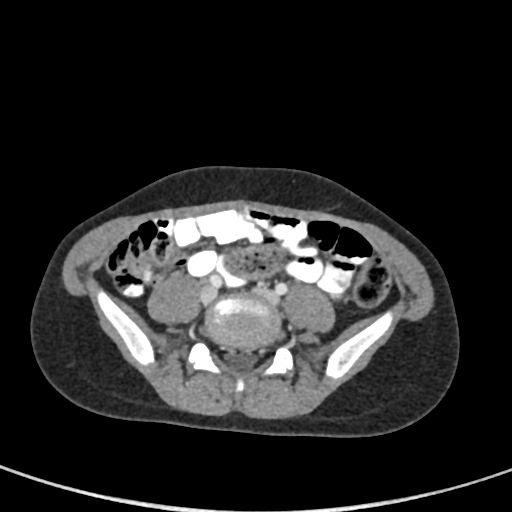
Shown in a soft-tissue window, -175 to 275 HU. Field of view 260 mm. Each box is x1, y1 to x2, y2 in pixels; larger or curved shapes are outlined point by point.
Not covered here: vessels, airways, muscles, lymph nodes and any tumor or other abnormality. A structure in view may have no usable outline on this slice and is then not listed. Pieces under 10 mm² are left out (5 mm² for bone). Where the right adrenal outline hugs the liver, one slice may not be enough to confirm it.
CT, axial slice, 6-year-old female, contrast given.
Outlined structures:
- Large bowel: outline [146, 219, 153, 220, 160, 231, 170, 235, 176, 245, 189, 254, 189, 259, 184, 266, 171, 270, 151, 264, 144, 265, 140, 275, 145, 290, 140, 295, 128, 297, 115, 288, 104, 263, 119, 241]; x1=222 y1=236 x2=293 y2=280; x1=351 y1=254 x2=392 y2=308; area 18.8 cm²
- Small bowel: outline [246, 205, 303, 220, 330, 220, 348, 226, 363, 234, 375, 253, 359, 268, 347, 293, 339, 299, 332, 299, 319, 286, 284, 271, 295, 256, 280, 247, 272, 235, 263, 235, 261, 241, 253, 243, 240, 239, 223, 244, 218, 244, 212, 236, 206, 236, 181, 247, 170, 233, 158, 227, 154, 219, 155, 216, 191, 218]; outline [201, 250, 216, 250, 219, 253, 223, 252, 221, 258, 221, 263, 223, 267, 230, 274, 248, 280, 249, 282, 237, 287, 228, 288, 220, 273, 214, 272, 202, 276, 192, 275, 188, 271, 187, 266, 191, 256, 195, 252]; area 25.2 cm²
- Bone: outline [101, 292, 104, 293, 145, 335, 152, 349, 152, 361, 143, 364, 132, 355, 124, 339, 108, 319, 98, 302, 98, 295]; outline [199, 343, 203, 344, 209, 351, 209, 355, 212, 362, 217, 368, 217, 371, 215, 372, 206, 369, 197, 369, 189, 360, 192, 348]; outline [228, 299, 239, 300, 242, 303, 246, 303, 248, 306, 252, 308, 259, 306, 262, 312, 258, 313, 256, 311, 249, 309, 240, 309, 238, 311, 233, 311, 231, 313, 221, 315, 215, 307, 222, 300]; x1=266 y1=348 x2=292 y2=373; outline [387, 313, 390, 314, 391, 321, 386, 330, 360, 354, 348, 370, 339, 377, 332, 377, 328, 375, 326, 369, 331, 355, 343, 343]
- Body surface (skin): outline [213, 165, 290, 168, 323, 176, 384, 212, 427, 247, 449, 285, 459, 335, 458, 359, 451, 383, 427, 414, 401, 429, 374, 436, 262, 435, 108, 417, 76, 405, 52, 386, 34, 355, 30, 323, 38, 288, 58, 245, 80, 223, 140, 188, 175, 172]